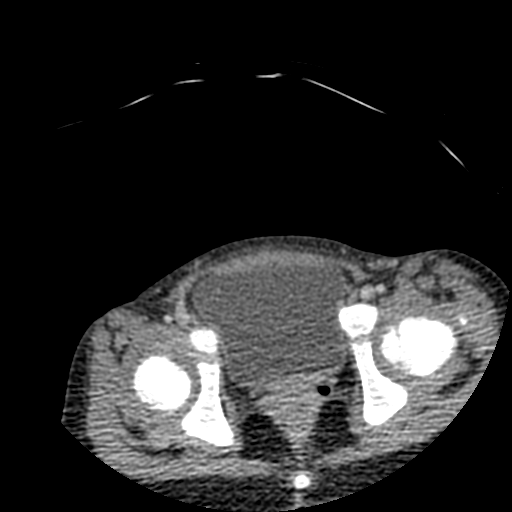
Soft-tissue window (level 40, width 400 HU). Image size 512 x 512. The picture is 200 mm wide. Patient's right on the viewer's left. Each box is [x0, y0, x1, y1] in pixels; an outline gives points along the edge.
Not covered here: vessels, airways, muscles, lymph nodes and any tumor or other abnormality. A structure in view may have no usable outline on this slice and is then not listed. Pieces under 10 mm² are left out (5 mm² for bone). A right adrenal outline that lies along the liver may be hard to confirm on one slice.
Transverse CT slice, female, 3 years old, with intravenous and oral contrast.
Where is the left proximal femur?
Outline 416,316 431,318 447,325 455,337 454,349 446,362 437,370 425,375 413,375 394,367 385,359 380,348 382,338 390,327 404,318.
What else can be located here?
- Right proximal femur: [134, 356, 190, 411]
- Urinary bladder: outline 282,259 326,264 344,277 345,292 337,307 344,361 337,370 315,377 261,387 238,385 230,379 218,339 198,313 192,294 204,278 225,268
- Rectum: outline 321,379 332,381 334,391 319,411 306,448 296,451 273,423 253,408 250,404 250,397 260,391
- Other bones: outline 201,362 209,365 218,365 217,395 220,399 219,404 223,416 233,434 231,438 233,442 228,445 217,445 209,443 200,437 190,436 181,425 185,415 198,400 201,392 201,376 197,366; [190, 330, 216, 353]; [294, 475, 309, 487]; [339, 304, 377, 337]; outline 365,341 370,343 372,359 379,373 393,383 400,385 407,393 406,402 399,409 383,423 371,426 369,426 370,424 363,416 363,386 357,366 356,355 352,346 355,343 360,346
- Skin surface: outline 278,234 317,236 383,254 426,250 460,252 490,268 510,288 507,299 510,308 489,360 461,408 418,453 390,473 312,510 308,510 308,506 279,511 232,511 209,507 200,510 191,503 147,487 121,473 93,453 71,431 64,417 70,366 80,340 96,320 175,268 229,242